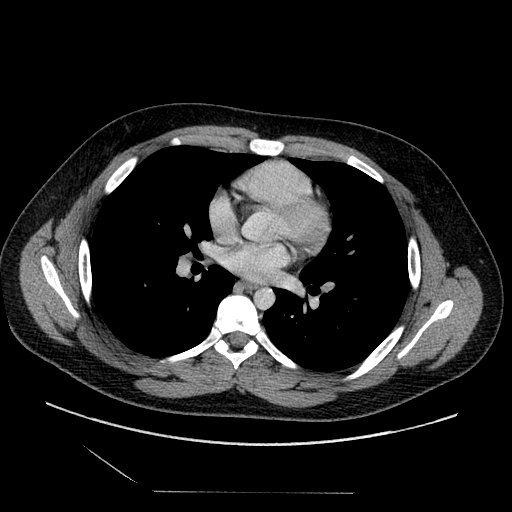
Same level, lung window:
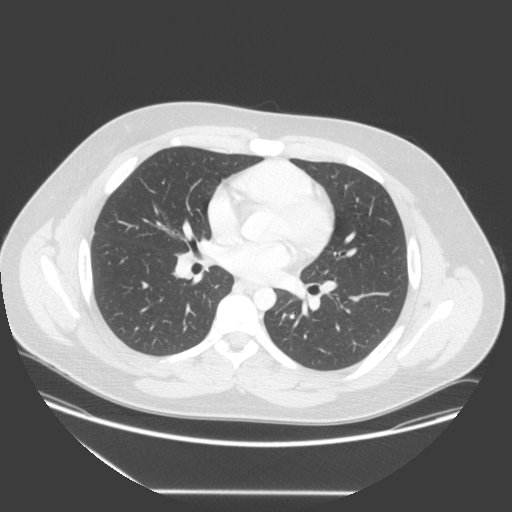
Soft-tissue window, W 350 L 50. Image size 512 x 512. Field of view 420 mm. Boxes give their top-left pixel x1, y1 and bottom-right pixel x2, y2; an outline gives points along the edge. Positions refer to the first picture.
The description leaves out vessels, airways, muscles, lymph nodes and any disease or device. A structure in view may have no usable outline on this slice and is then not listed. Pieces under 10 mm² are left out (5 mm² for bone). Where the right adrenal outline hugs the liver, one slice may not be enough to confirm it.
Pediatric CT, axial slice, 15-year-old male, with intravenous and oral contrast.
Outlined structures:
[{"structure": "spinal canal", "location": ["outline [234, 331, 241, 331, 246, 336, 246, 343, 239, 348, 234, 348, 228, 344, 228, 337]"]},
{"structure": "right lung", "location": ["outline [172, 146, 193, 146, 224, 154, 251, 154, 261, 160, 234, 173, 217, 186, 207, 206, 210, 237, 197, 241, 195, 249, 177, 257, 173, 273, 178, 278, 198, 282, 202, 273, 214, 265, 233, 277, 231, 290, 217, 304, 209, 331, 196, 345, 178, 353, 148, 355, 119, 339, 100, 313, 94, 298, 90, 243, 106, 199, 139, 164, 155, 152] with a hole [186, 221, 192, 228, 190, 240, 183, 233, 182, 226]", "x1=192 y1=263 x2=202 y2=273"], "area": "about 145.9 cm² on this slice"},
{"structure": "left lung", "location": ["outline [295, 158, 345, 164, 372, 178, 387, 191, 403, 225, 407, 250, 407, 294, 401, 312, 389, 332, 360, 361, 341, 369, 320, 371, 301, 365, 276, 346, 264, 324, 264, 313, 276, 302, 276, 289, 286, 290, 302, 300, 301, 312, 306, 316, 308, 309, 316, 310, 320, 306, 320, 297, 336, 286, 328, 279, 319, 285, 318, 293, 312, 294, 308, 290, 311, 284, 303, 282, 300, 277, 328, 243, 334, 225, 334, 210, 324, 188, 292, 162] with a hole [351, 233, 354, 236, 347, 242, 345, 239] with a hole [354, 248, 356, 251, 347, 256, 346, 254] with a hole [353, 295, 361, 297, 354, 301, 351, 298]"], "area": "about 120.4 cm² on this slice"},
{"structure": "heart", "location": ["outline [270, 158, 287, 160, 322, 189, 329, 202, 332, 224, 324, 244, 309, 260, 286, 279, 265, 283, 234, 273, 218, 262, 212, 245, 209, 205, 224, 183]"], "area": "about 78.1 cm² on this slice"},
{"structure": "esophagus", "location": ["outline [242, 280, 253, 282, 257, 284, 258, 287, 246, 293, 244, 290, 244, 284]"], "area": "about 1.0 cm² on this slice"},
{"structure": "skeleton", "location": ["outline [43, 256, 48, 260, 55, 270, 59, 280, 59, 284, 69, 300, 71, 306, 76, 312, 77, 316, 72, 314, 62, 297, 47, 281, 42, 267]", "outline [83, 240, 85, 241, 88, 249, 91, 273, 91, 284, 87, 298, 84, 295, 82, 285, 80, 282, 80, 273, 78, 265, 79, 249]", "outline [132, 159, 135, 160, 135, 163, 130, 171, 113, 189, 110, 191, 106, 191, 105, 188, 111, 176, 124, 163]", "outline [236, 295, 243, 296, 251, 302, 257, 315, 260, 331, 280, 353, 293, 363, 293, 367, 277, 360, 263, 345, 268, 345, 265, 339, 260, 341, 255, 333, 251, 334, 238, 329, 221, 332, 217, 339, 218, 341, 222, 340, 225, 342, 228, 353, 244, 353, 244, 347, 250, 341, 256, 344, 257, 348, 254, 353, 242, 360, 236, 368, 227, 357, 215, 348, 215, 342, 196, 355, 176, 360, 170, 359, 202, 343, 208, 344, 214, 341, 216, 338, 212, 333, 212, 329, 219, 330, 216, 325, 219, 306, 226, 298]", "x1=174 y1=139 x2=179 y2=143", "outline [254, 140, 279, 142, 283, 146, 280, 151, 274, 155, 268, 153, 258, 153, 252, 150, 250, 145]", "outline [351, 156, 358, 160, 367, 162, 371, 168, 381, 177, 382, 180, 380, 181, 361, 169, 354, 167, 348, 163, 348, 159]", "outline [399, 328, 402, 329, 401, 333, 391, 349, 372, 368, 358, 376, 350, 377, 361, 367, 373, 351]", "outline [448, 300, 452, 302, 452, 306, 449, 313, 444, 318, 434, 320, 429, 324, 413, 345, 402, 356, 399, 357, 399, 353, 411, 342, 419, 330, 433, 315, 438, 306, 441, 303]", "outline [412, 238, 415, 240, 419, 255, 419, 280, 416, 286, 412, 284, 408, 269, 408, 250, 409, 243]"]},
{"structure": "outer skin contour", "location": ["outline [179, 102, 353, 122, 396, 136, 424, 152, 453, 184, 483, 234, 499, 270, 503, 289, 501, 321, 483, 357, 449, 383, 383, 413, 340, 423, 288, 423, 172, 415, 132, 407, 85, 387, 23, 346, 10, 325, 0, 272, 1, 245, 18, 216, 60, 165, 100, 128, 143, 108]"]}]